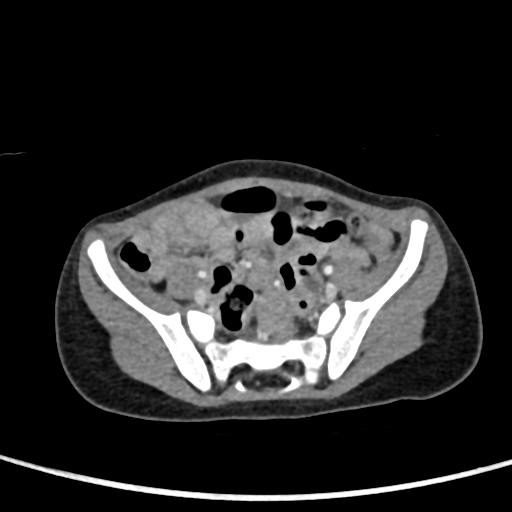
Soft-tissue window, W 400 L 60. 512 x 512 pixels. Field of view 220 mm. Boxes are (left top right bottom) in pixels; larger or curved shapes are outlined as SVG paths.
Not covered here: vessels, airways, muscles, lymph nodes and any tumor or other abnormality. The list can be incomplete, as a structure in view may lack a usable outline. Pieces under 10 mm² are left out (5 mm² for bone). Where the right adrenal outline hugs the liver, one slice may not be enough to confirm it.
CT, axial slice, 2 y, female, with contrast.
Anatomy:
| Organ or tissue | Where |
|---|---|
| Small intestine | outline M197 201L208 202L230 214L258 215L278 210L289 213L293 226V249L278 261L275 268L277 278L271 285L258 290L247 283L237 282L223 292L217 304L211 305L206 292L208 274L200 265L178 263L162 280L154 283L138 279L124 269L118 251L131 234L156 216Z with a hole M206 244L214 251L211 259L200 256L177 258L166 252L169 245L194 248Z with a hole M236 247L253 262L251 270L243 266L231 270L227 266L226 263L235 258Z; 19.2 cm² |
| Large intestine | outline M251 185H266L271 187L278 196V203L275 209L261 213H233L220 207L219 199L224 193Z; outline M316 197L344 204L388 230L393 237L391 252L385 261L371 269L325 264L321 271L323 288L317 306L307 316L295 315V334L277 343L260 328L252 312L265 290L281 285L278 266L295 247L292 207Z; 19.8 cm² |
| Rectum | outline M241 283L248 285L255 291L256 300L249 313V319L246 328L239 333H230L222 327L218 317L217 308L226 291L232 286Z; 2.7 cm² |
| Bones | outline M96 240L103 243L111 268L120 282L135 298L160 314L178 313L180 315V323L207 370L209 378L207 389L199 388L183 375L153 324L104 283L87 251Z; outline M190 310L208 314L213 318L214 328L210 341L221 345L230 344L236 340L262 345H283L290 340L301 341L314 336L321 337L325 343V356L314 370L315 381L309 382L306 379L307 369L299 358L285 359L276 367L267 369H256L243 361L231 366L225 379H219L206 352L208 343L199 341L190 330L187 320V313Z; (284 377 300 391); (318 303 339 334); outline M417 219L425 222L427 229L416 268L376 312L353 358L344 370L336 378H331L328 372L331 339L346 313V300L361 302L371 297L388 281L405 255L410 239L411 223Z |
| Skin surface | outline M241 159L304 164L362 188L409 197L431 207L459 244L477 291L482 344L470 373L451 389L433 397L288 420L151 421L112 413L85 399L63 369L54 323L58 281L78 233L91 220L106 212L210 166Z |